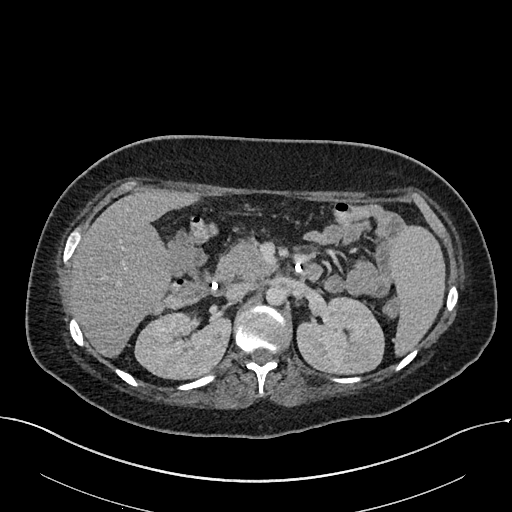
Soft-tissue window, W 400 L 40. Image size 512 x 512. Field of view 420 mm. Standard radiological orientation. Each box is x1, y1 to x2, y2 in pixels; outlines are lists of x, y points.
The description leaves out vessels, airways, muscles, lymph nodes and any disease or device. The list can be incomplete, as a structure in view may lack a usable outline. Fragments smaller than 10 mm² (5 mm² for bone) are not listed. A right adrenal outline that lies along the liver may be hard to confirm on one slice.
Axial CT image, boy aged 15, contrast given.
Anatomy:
The vertebral canal is at outline [257, 349, 266, 349, 269, 351, 270, 358, 267, 362, 260, 364, 253, 360, 252, 353]. Liver: outline [149, 190, 192, 192, 201, 198, 168, 210, 151, 222, 168, 256, 169, 287, 162, 299, 138, 322, 120, 352, 114, 357, 107, 357, 94, 347, 74, 313, 74, 261, 91, 226, 105, 210, 122, 198]. The spleen is at outline [407, 226, 419, 226, 434, 237, 443, 256, 445, 283, 440, 308, 427, 331, 409, 351, 396, 355, 400, 302, 389, 258, 395, 235]. Pancreas: outline [241, 241, 248, 242, 256, 246, 259, 258, 273, 264, 275, 270, 272, 274, 256, 280, 232, 282, 214, 277, 218, 262, 231, 247]. Duodenum: outline [212, 281, 224, 282, 227, 287, 226, 292, 220, 296, 210, 295, 206, 288, 206, 284]. Small bowel at outline [182, 227, 190, 233, 192, 242, 195, 245, 201, 247, 207, 256, 204, 265, 200, 269, 199, 275, 195, 278, 172, 277, 171, 259, 166, 248, 166, 242, 172, 233]; outline [207, 222, 213, 222, 217, 225, 217, 235, 213, 237, 210, 235, 206, 226]; outline [309, 261, 317, 263, 322, 269, 321, 275, 316, 283, 312, 283, 306, 277, 297, 275, 292, 269, 295, 263, 302, 264]; outline [363, 220, 368, 220, 371, 223, 370, 227, 362, 232, 360, 238, 356, 242, 347, 246, 326, 245, 315, 241, 307, 240, 302, 237, 307, 231, 312, 229, 318, 232, 322, 232, 332, 224, 347, 225, 354, 224]; outline [386, 210, 396, 213, 405, 222, 405, 225, 394, 233, 389, 247, 388, 266, 392, 282, 388, 294, 379, 299, 369, 295, 352, 295, 345, 290, 335, 294, 329, 293, 323, 285, 329, 276, 338, 275, 345, 278, 352, 271, 353, 263, 357, 260, 376, 264, 375, 250, 379, 243, 376, 227]. Large bowel: outline [205, 267, 210, 268, 212, 271, 211, 279, 204, 284, 204, 288, 207, 293, 205, 297, 182, 308, 166, 308, 158, 314, 150, 313, 167, 296, 172, 282, 175, 279, 183, 278, 185, 280, 194, 280, 200, 278]; outline [192, 215, 201, 216, 204, 222, 209, 238, 204, 243, 197, 244, 194, 241, 190, 231, 189, 222, 190, 216]; outline [339, 201, 345, 202, 351, 206, 379, 204, 384, 212, 377, 221, 372, 218, 369, 218, 350, 223, 341, 223, 336, 219, 332, 210, 332, 205]; outline [393, 296, 397, 298, 398, 312, 394, 318, 390, 318, 383, 313, 382, 307]. The right kidney is at outline [173, 312, 185, 314, 190, 319, 190, 330, 181, 337, 185, 341, 219, 318, 230, 320, 231, 331, 227, 348, 217, 364, 207, 373, 190, 379, 169, 379, 152, 373, 136, 358, 134, 348, 141, 331, 151, 321]. The left kidney is at outline [335, 297, 351, 298, 363, 304, 381, 329, 384, 339, 383, 354, 379, 363, 368, 371, 354, 374, 321, 371, 313, 367, 300, 353, 297, 341, 299, 325, 307, 321, 333, 327, 329, 303]. The bone is at outline [74, 232, 77, 232, 79, 234, 79, 239, 71, 255, 66, 260, 64, 260, 64, 250, 66, 243, 72, 233]; outline [72, 320, 75, 321, 81, 332, 81, 344, 75, 341, 70, 332, 70, 323]; outline [116, 370, 120, 370, 129, 374, 135, 381, 136, 385, 128, 383, 117, 373]; outline [207, 376, 211, 376, 212, 379, 203, 385, 192, 387, 189, 389, 180, 388, 181, 386, 189, 384]; outline [240, 327, 243, 333, 245, 332, 248, 335, 251, 334, 253, 336, 256, 336, 274, 346, 275, 349, 272, 350, 264, 346, 259, 346, 249, 351, 244, 350, 236, 342, 236, 334]; outline [251, 362, 259, 366, 263, 366, 268, 362, 276, 363, 276, 366, 266, 373, 261, 393, 258, 386, 258, 376, 256, 372, 247, 367, 247, 364]; outline [257, 306, 265, 306, 273, 309, 282, 317, 283, 321, 279, 322, 264, 311, 253, 311, 253, 309]; x1=336 y1=378 x2=358 y2=383; x1=397 y1=351 x2=416 y2=369; outline [452, 288, 455, 288, 457, 293, 457, 299, 453, 307, 449, 309, 447, 306, 447, 300, 450, 290]. Body surface (skin) at outline [172, 134, 359, 142, 404, 154, 436, 172, 455, 189, 471, 211, 493, 267, 497, 317, 491, 338, 481, 354, 448, 381, 390, 413, 337, 421, 265, 439, 161, 433, 121, 421, 85, 401, 45, 371, 28, 345, 26, 294, 38, 241, 62, 193, 87, 168, 123, 146].